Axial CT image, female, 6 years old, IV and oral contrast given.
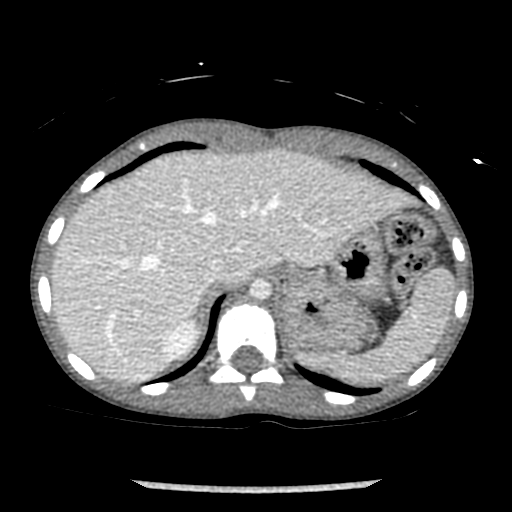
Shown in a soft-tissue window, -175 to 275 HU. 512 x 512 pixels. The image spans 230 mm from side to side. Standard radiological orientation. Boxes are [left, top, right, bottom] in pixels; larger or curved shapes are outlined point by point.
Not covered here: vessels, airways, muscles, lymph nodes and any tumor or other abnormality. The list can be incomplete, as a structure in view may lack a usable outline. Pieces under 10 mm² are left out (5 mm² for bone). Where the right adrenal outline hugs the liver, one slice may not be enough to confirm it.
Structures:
The spinal canal is at [233, 346, 261, 374]. The right lung is at outline 175,142 186,142 190,145 188,147 183,147 180,149 162,151 152,157 139,162 135,166 130,167 133,163 145,154; outline 202,349 202,355 190,369 188,369 180,375 172,376 176,371 185,366 194,358; [211, 304, 218, 325]. Left lung at [303, 371, 360, 393]; outline 366,163 387,170 402,180 409,188 408,189 395,183 391,183 387,179 377,175 365,165. Liver at outline 240,151 281,151 357,162 372,176 427,206 403,208 381,217 356,234 332,257 311,268 281,263 222,273 165,338 159,373 137,381 116,380 100,373 69,343 54,310 52,276 65,226 93,192 160,156. The spleen is at outline 439,267 446,268 451,274 453,295 439,339 420,363 382,383 363,386 297,363 296,357 302,353 359,354 379,345 406,309 420,278. The stomach is at outline 365,232 378,235 387,255 390,300 385,306 370,309 378,316 381,325 380,340 363,350 322,353 289,350 276,335 275,297 282,276 292,269 314,269. Large intestine at outline 405,214 420,214 434,223 435,236 431,247 437,258 434,265 416,281 411,295 407,299 401,300 395,298 391,292 391,257 386,249 385,226 390,216. The right kidney is at [162, 322, 198, 357]. Bones at [38, 277, 51, 311]; [48, 218, 64, 243]; [68, 353, 94, 379]; [80, 172, 104, 192]; [142, 383, 167, 395]; [210, 366, 245, 382]; [217, 304, 275, 361]; [240, 386, 255, 400]; [251, 368, 282, 383]; [325, 392, 353, 404]; [408, 359, 435, 385]; [419, 186, 439, 208]; [452, 238, 464, 260]; [455, 291, 466, 317]. The skin surface is at outline 196,118 234,120 264,127 313,125 348,130 393,148 434,184 453,211 466,238 473,272 473,299 467,324 453,353 423,390 387,409 344,420 308,421 265,415 188,420 137,413 112,405 85,390 63,370 42,336 30,293 34,250 48,215 74,181 129,139 163,124.